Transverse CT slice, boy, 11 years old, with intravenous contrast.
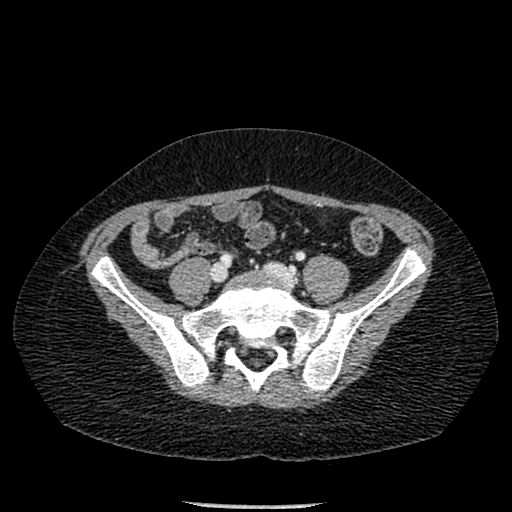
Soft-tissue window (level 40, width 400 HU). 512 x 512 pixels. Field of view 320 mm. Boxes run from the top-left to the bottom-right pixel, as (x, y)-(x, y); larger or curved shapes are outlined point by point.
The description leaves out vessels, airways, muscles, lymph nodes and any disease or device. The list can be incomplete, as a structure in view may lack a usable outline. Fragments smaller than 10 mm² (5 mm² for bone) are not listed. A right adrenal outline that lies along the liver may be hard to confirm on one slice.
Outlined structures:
Small intestine: outline (176, 206) (183, 206) (184, 210) (175, 218) (168, 231) (163, 231) (154, 225) (150, 225) (147, 230) (147, 236) (158, 252) (161, 255) (169, 252) (182, 241) (188, 232) (193, 232) (203, 237) (214, 244) (217, 249) (207, 255) (188, 255) (162, 268) (154, 268) (141, 263) (134, 256) (130, 246) (129, 235) (134, 224) (151, 212); outline (231, 200) (252, 200) (257, 202) (262, 210) (260, 218) (263, 221) (269, 222) (273, 226) (276, 235) (275, 238) (263, 247) (256, 249) (248, 248) (243, 239) (245, 232) (244, 227) (234, 220) (228, 222) (220, 221) (216, 219) (210, 211) (210, 206) (213, 204)
Large intestine: outline (358, 216) (366, 216) (372, 218) (381, 224) (382, 243) (377, 254) (373, 256) (364, 255) (360, 253) (354, 244) (350, 230) (350, 222) (355, 217)
Bones: outline (104, 257) (109, 259) (126, 289) (149, 310) (170, 317) (186, 342) (201, 355) (208, 372) (202, 382) (192, 385) (184, 383) (176, 373) (169, 352) (158, 333) (132, 306) (92, 274) (100, 259); outline (268, 287) (287, 292) (307, 308) (326, 310) (329, 321) (319, 338) (308, 344) (309, 349) (301, 365) (273, 370) (256, 390) (239, 368) (224, 362) (226, 352) (233, 349) (249, 370) (262, 372) (276, 360) (278, 352) (275, 346) (285, 351) (287, 360) (291, 358) (298, 342) (292, 327) (280, 325) (270, 336) (252, 340) (243, 336) (235, 325) (227, 325) (215, 336) (217, 361) (213, 363) (208, 360) (195, 336) (184, 328) (182, 319) (210, 306) (229, 290) (247, 288) (259, 291); outline (408, 250) (415, 252) (425, 269) (361, 320) (344, 350) (339, 371) (328, 387) (324, 389) (309, 387) (302, 377) (306, 361) (308, 356) (326, 339) (336, 315) (357, 310) (372, 301) (390, 282)
Skin surface: outline (230, 128) (301, 130) (350, 144) (391, 168) (431, 199) (467, 238) (491, 288) (497, 312) (497, 337) (472, 391) (451, 420) (433, 437) (396, 449) (343, 459) (278, 461) (253, 457) (233, 461) (199, 461) (164, 457) (104, 443) (75, 431) (56, 415) (39, 391) (16, 344) (13, 320) (22, 285) (46, 244) (78, 209) (157, 150) (194, 134)